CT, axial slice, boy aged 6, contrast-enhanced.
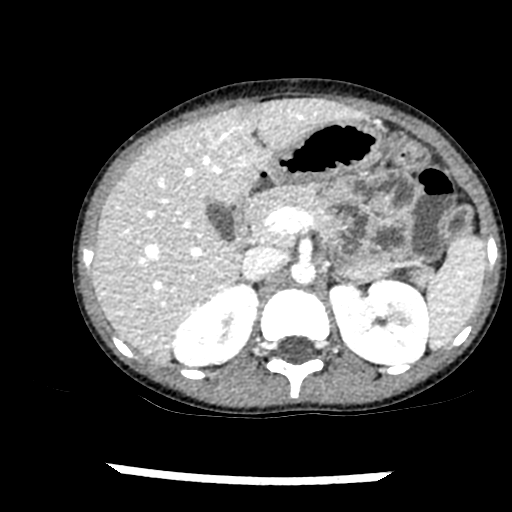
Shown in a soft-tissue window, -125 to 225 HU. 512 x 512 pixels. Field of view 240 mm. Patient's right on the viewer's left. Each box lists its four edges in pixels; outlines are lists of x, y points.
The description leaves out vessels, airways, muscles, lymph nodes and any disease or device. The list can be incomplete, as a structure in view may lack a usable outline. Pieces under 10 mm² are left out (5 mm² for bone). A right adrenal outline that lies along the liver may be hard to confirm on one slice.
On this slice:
Spinal canal: outline (287, 336) (303, 336) (309, 338) (313, 343) (317, 355) (307, 361) (296, 365) (283, 360) (278, 354) (278, 342) (282, 338)
Liver: outline (290, 98) (338, 102) (363, 112) (367, 118) (333, 120) (312, 128) (272, 157) (237, 203) (215, 196) (203, 200) (200, 212) (215, 239) (225, 248) (239, 249) (237, 280) (212, 292) (182, 316) (171, 336) (171, 360) (168, 363) (161, 364) (145, 357) (109, 322) (92, 282) (96, 235) (112, 188) (135, 157) (162, 134) (238, 106)
Gallbladder: outline (208, 199) (221, 200) (228, 203) (233, 208) (237, 222) (237, 240) (234, 244) (230, 246) (223, 244) (204, 217) (203, 206)
Spleen: outline (464, 235) (477, 236) (485, 246) (485, 271) (481, 292) (466, 325) (447, 344) (433, 350) (429, 343) (430, 314) (427, 291) (444, 264) (450, 245)
Stomach: outline (338, 121) (365, 121) (381, 130) (385, 143) (379, 156) (358, 171) (334, 177) (287, 184) (274, 175) (269, 166) (272, 159) (308, 132)
Pancreas: outline (282, 186) (308, 186) (318, 191) (324, 197) (329, 210) (342, 221) (343, 235) (338, 239) (325, 237) (307, 209) (298, 205) (287, 205) (270, 212) (262, 221) (270, 233) (280, 234) (282, 241) (274, 245) (256, 244) (240, 247) (237, 205) (242, 200) (256, 194); outline (353, 253) (385, 254) (390, 260) (390, 274) (383, 278) (370, 282) (357, 282) (341, 277) (337, 273) (337, 267) (348, 255); outline (425, 266) (430, 266) (434, 268) (435, 274) (429, 282) (425, 291) (423, 292) (407, 277) (406, 274) (410, 270)
Duodenum: outline (266, 165) (268, 166) (276, 180) (282, 184) (271, 189) (255, 193) (245, 199) (244, 198) (248, 190) (261, 170)
Small intestine: outline (378, 160) (414, 172) (439, 165) (451, 174) (457, 200) (439, 225) (444, 250) (435, 261) (395, 260) (381, 251) (353, 251) (337, 264) (332, 263) (327, 240) (341, 240) (346, 233) (346, 225) (332, 211) (324, 194) (307, 182) (349, 176)
Large intestine: outline (395, 131) (405, 132) (421, 143) (428, 151) (431, 157) (431, 161) (424, 167) (415, 170) (399, 167) (386, 162) (383, 159) (382, 154) (387, 144) (388, 134); outline (462, 203) (469, 204) (473, 209) (473, 231) (471, 233) (463, 233) (447, 244) (443, 240) (441, 234) (442, 222) (449, 212) (458, 204)
Right kidney: outline (238, 285) (250, 286) (258, 302) (255, 322) (242, 348) (225, 362) (203, 367) (185, 365) (177, 360) (172, 351) (172, 341) (185, 316) (217, 292)
Left kidney: outline (380, 280) (408, 284) (425, 301) (429, 329) (424, 351) (415, 361) (392, 365) (375, 363) (353, 352) (342, 338) (330, 302) (331, 289) (337, 285) (353, 286) (365, 296) (368, 288)
Bones: left=84, top=250, right=92, bottom=263; left=115, top=339, right=130, bottom=355; left=183, top=370, right=202, bottom=379; outline (286, 291) (301, 291) (311, 294) (323, 305) (329, 326) (323, 344) (318, 345) (313, 339) (305, 335) (293, 334) (280, 338) (271, 347) (264, 345) (266, 342) (263, 334) (265, 309) (273, 298); outline (274, 359) (282, 360) (293, 365) (299, 365) (311, 360) (319, 360) (322, 363) (322, 366) (318, 370) (309, 373) (302, 380) (297, 395) (293, 396) (290, 392) (291, 386) (289, 380) (283, 374) (276, 371) (272, 371) (268, 368) (268, 363); left=388, top=365, right=407, bottom=373; left=454, top=328, right=469, bottom=344; left=488, top=240, right=497, bottom=262
Skin surface: outline (273, 78) (325, 78) (351, 82) (413, 106) (440, 125) (462, 147) (491, 190) (510, 249) (509, 272) (495, 314) (479, 343) (458, 367) (428, 389) (406, 400) (370, 411) (286, 412) (258, 417) (236, 417) (199, 409) (164, 397) (127, 375) (102, 350) (82, 316) (72, 277) (74, 232) (86, 193) (109, 157) (147, 123) (186, 100) (221, 86)